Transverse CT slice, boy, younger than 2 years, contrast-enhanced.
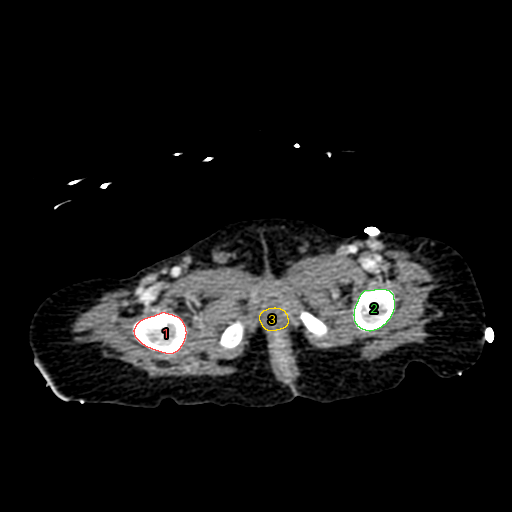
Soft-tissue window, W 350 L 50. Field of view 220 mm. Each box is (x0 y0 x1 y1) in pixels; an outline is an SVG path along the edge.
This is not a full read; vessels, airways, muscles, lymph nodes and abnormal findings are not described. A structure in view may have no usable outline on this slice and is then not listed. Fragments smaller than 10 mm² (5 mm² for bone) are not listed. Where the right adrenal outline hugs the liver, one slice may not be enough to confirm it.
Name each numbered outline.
1: upper right femur
2: upper left femur
3: rectum
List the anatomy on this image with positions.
[{"structure": "rectum", "location": ["outline M274 307L280 308L285 311L288 318V323L283 328L276 330H267L262 326L259 320V315L263 310Z"]},
{"structure": "upper right femur", "location": ["outline M161 312L179 317L185 326L186 334L184 341L180 348L173 353H165L147 347L134 335L133 330L140 320Z"]},
{"structure": "upper left femur", "location": ["outline M374 289L389 290L393 294L394 309L390 318L385 324L377 329L369 331L357 326L354 321L353 314L360 294L364 290Z"]},
{"structure": "remaining bones", "location": ["(220 323 242 347)", "(300 312 326 335)"]},
{"structure": "body surface (skin)", "location": ["outline M259 218L297 219L340 234L386 230L424 236L447 244L465 260L479 289L488 324V339L482 352L468 368L454 375L415 368L392 387L370 395L336 401L296 400L268 407L177 403L132 407L86 403L65 399L49 387L34 361L29 331L36 310L50 295L83 280L131 274L183 250L224 226Z"]}]